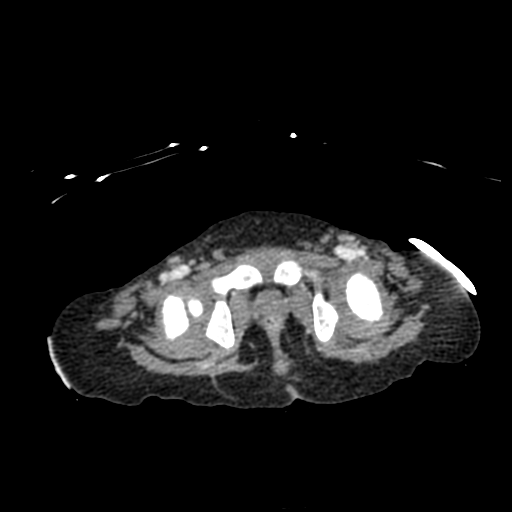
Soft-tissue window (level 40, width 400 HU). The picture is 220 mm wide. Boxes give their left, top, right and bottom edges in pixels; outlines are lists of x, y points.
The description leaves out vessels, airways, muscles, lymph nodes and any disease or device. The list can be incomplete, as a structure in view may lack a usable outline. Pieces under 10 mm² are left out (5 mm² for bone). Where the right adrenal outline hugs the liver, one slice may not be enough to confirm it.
Transverse CT slice, male, younger than 2 years, contrast-enhanced.
On this slice:
The rectum is at left=259, top=314, right=284, bottom=330. Prostate at left=254, top=289, right=285, bottom=314. Right femoral head at left=161, top=294, right=188, bottom=342; left=188, top=297, right=203, bottom=318. Left proximal femur at left=347, top=273, right=381, bottom=319. Other bones at left=206, top=301, right=234, bottom=348; outline (240, 265) (249, 265) (255, 268) (259, 272) (261, 280) (245, 288) (238, 289) (231, 287) (224, 294) (215, 291) (212, 284) (213, 280) (226, 276); left=274, top=261, right=300, bottom=284; left=312, top=294, right=337, bottom=341. Skin surface at outline (264, 210) (305, 214) (388, 244) (422, 245) (436, 250) (451, 261) (467, 281) (479, 323) (475, 347) (463, 359) (422, 366) (388, 387) (363, 397) (333, 404) (300, 406) (276, 413) (197, 405) (172, 399) (115, 403) (81, 394) (61, 379) (52, 363) (49, 338) (57, 317) (70, 302) (129, 280) (226, 218).